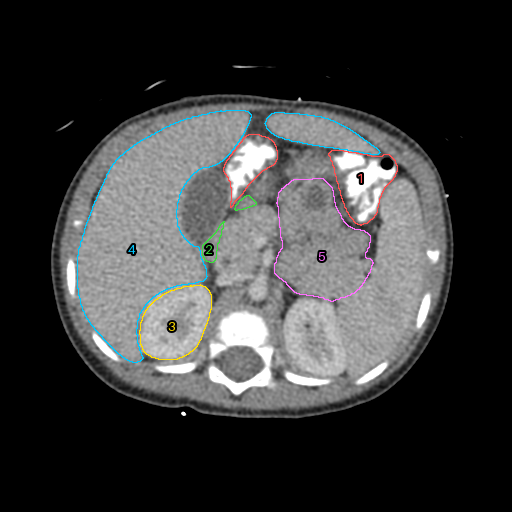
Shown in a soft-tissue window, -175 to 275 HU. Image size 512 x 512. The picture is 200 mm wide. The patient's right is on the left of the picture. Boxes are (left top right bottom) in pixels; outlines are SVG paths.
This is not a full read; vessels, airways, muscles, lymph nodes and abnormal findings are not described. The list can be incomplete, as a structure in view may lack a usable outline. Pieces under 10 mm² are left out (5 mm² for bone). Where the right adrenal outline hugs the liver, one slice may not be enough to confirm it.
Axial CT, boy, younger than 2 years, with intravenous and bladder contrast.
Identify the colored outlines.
1: large intestine
2: duodenum
3: right kidney
4: liver
5: small intestine
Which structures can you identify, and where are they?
- Liver: outline M220 110H245L251 117L243 135L222 161L203 167L190 177L181 190L176 210L177 225L183 236L199 247L207 276L203 281L168 288L145 305L136 329L143 358L137 362L129 361L94 329L80 304L77 255L86 222L106 174L120 155L170 124Z; outline M274 112L299 113L328 118L349 128L380 152L378 154L363 153L312 145L278 137L271 133L264 123L266 118Z; about 36.3 cm² on this slice
- Right kidney: outline M200 284L211 294V309L197 346L177 359H158L146 354L140 344L139 330L147 307L170 290Z; about 6.4 cm² on this slice
- Gallbladder: outline M204 168H215L225 176L229 186L230 198L227 209L217 227L204 241L194 244L180 228L178 209L182 192L187 183L198 171Z; about 4.5 cm² on this slice
- Duodenum: (202 221 224 262); (234 195 256 210); about 1.0 cm² on this slice
- Pancreas: outline M260 204H268L275 211L277 232L275 236L260 235L251 243L252 247L261 255L259 266L250 272L218 273L214 271L213 266L218 256V248L226 221L233 214Z; about 4.4 cm² on this slice
- Spinal canal: (218 345 260 380)
- Large intestine: outline M248 134H259L271 139L276 146L277 159L273 165L263 170L247 186L230 207V182L223 171V167L232 152Z; outline M331 150H343L372 156L389 154L395 160L397 165L395 176L384 188L377 212L367 223L361 225L355 223L344 207L334 168L328 155Z; about 8.4 cm² on this slice
- Stomach: (248 170 278 203); (284 149 331 178); about 2.7 cm² on this slice
- Small intestine: outline M312 178H323L332 187L335 205L349 226L370 235L365 253L373 262L370 272L354 293L333 301L296 293L274 273V263L282 247L276 203L278 192L293 179Z; about 13.4 cm² on this slice
- Left kidney: outline M301 296L325 300L335 309L346 356L345 368L337 375H309L295 367L289 358L284 345L282 323L290 305Z; about 6.3 cm² on this slice
- Spleen: outline M398 178H404L413 185L419 200L425 266L421 295L411 325L396 347L368 370L349 377L337 303L357 293L372 272L377 251L380 203L386 189Z; about 15.1 cm² on this slice
- Skeleton: (67 260 75 295); outline M95 333L117 356L118 358L116 360L105 354L96 344L92 337Z; (156 362 195 373); outline M243 311L259 316L267 329L268 334L264 345L273 349L269 366L270 383L272 385L250 386L235 394L224 384L210 379L208 372L211 366L217 368L230 380L239 383L251 379L266 364L251 346L229 345L212 356L210 354V344L212 342L223 343L218 335L222 319L233 312Z; (286 372 329 385); (357 362 387 383); (416 294 430 327); (427 250 439 261)
- Outer skin contour: outline M209 94L257 95L356 108L396 126L430 158L439 175L450 216L452 267L448 293L426 347L409 370L381 394L349 408L310 417L222 416L152 404L121 393L97 376L71 343L55 299L51 254L59 210L77 170L111 130L134 115L182 97Z